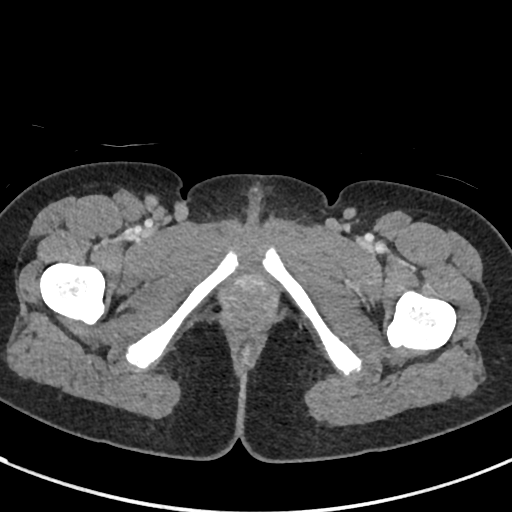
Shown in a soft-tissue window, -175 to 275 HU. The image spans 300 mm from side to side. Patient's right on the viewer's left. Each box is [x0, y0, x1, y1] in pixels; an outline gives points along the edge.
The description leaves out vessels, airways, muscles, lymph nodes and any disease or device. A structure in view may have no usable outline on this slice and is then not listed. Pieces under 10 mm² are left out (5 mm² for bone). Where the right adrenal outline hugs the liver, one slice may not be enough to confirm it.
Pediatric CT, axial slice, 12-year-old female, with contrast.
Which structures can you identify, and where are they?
The upper right femur is at outline 57,263 90,266 101,273 104,280 101,300 104,309 100,317 92,324 58,313 45,303 40,290 40,279 47,268. The upper left femur is at outline 410,290 430,299 442,300 452,307 456,318 455,326 448,339 441,346 433,349 416,349 402,345 397,347 390,345 387,338 387,328 394,318 396,303 404,293. The remaining bones are at outline 230,252 235,254 237,259 237,265 234,270 213,287 184,317 160,355 144,368 129,362 126,357 128,348 166,322 195,287 209,276; outline 270,248 274,249 286,271 301,286 328,329 360,360 360,368 358,370 353,369 345,374 336,366 330,358 311,320 284,286 264,267 263,260 266,252. The body surface (skin) is at outline 111,160 157,164 186,184 227,174 276,174 297,178 334,195 356,182 397,182 448,196 475,210 510,242 511,247 510,407 450,435 396,451 312,463 269,463 241,448 234,448 214,459 190,461 91,443 55,431 1,404 1,208 31,184 54,172.